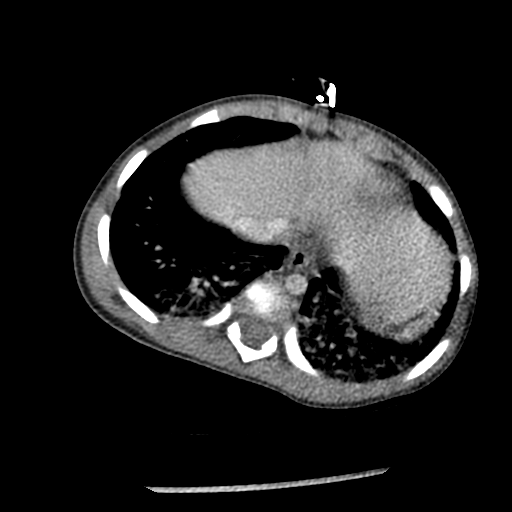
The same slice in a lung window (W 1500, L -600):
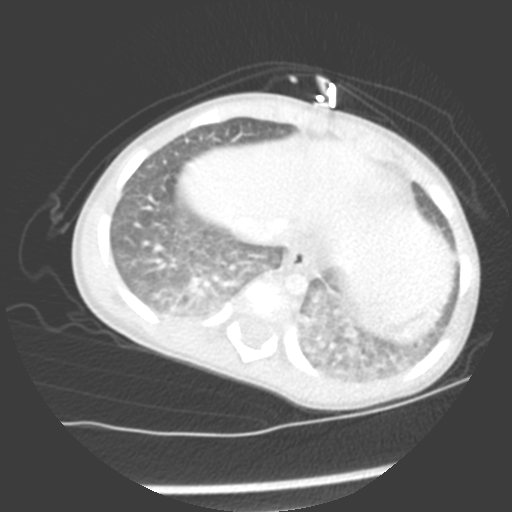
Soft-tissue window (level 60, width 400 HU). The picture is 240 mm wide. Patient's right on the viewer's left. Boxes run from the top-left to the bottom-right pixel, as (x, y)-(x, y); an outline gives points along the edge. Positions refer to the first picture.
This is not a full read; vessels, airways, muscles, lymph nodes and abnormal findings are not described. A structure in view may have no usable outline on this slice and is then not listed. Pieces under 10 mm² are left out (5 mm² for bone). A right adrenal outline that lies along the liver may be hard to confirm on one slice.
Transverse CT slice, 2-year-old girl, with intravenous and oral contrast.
Outlined structures:
| Label | Position |
|---|---|
| Vertebral canal | (240, 316)-(271, 346) |
| Right lung | outline (238, 114) (284, 120) (294, 124) (298, 130) (285, 141) (218, 151) (197, 160) (186, 177) (187, 192) (200, 212) (234, 232) (258, 242) (285, 246) (287, 260) (277, 271) (254, 281) (238, 296) (205, 317) (161, 315) (130, 292) (114, 269) (109, 247) (112, 204) (123, 184) (157, 145) (187, 128); area 46.4 cm² |
| Left lung | outline (325, 266) (335, 268) (342, 275) (348, 295) (367, 326) (402, 340) (417, 336) (431, 325) (446, 300) (456, 272) (459, 300) (448, 332) (422, 359) (388, 379) (358, 383) (324, 375) (310, 364) (302, 352) (297, 310) (308, 280); outline (418, 184) (427, 191) (436, 205) (448, 219) (453, 229) (456, 240) (455, 250) (452, 251) (448, 248) (443, 240) (422, 219) (413, 207) (410, 201) (409, 189) (410, 186); area 23.9 cm² |
| Heart | (360, 166)-(393, 194); area 1.7 cm² |
| Esophagus | (285, 240)-(319, 273); area 2.1 cm² |
| Liver | outline (292, 138) (324, 140) (354, 150) (361, 161) (359, 190) (369, 196) (399, 195) (441, 237) (448, 263) (448, 294) (444, 303) (429, 303) (397, 324) (388, 334) (380, 333) (362, 319) (347, 275) (332, 261) (323, 241) (310, 230) (298, 227) (274, 241) (254, 243) (206, 218) (187, 199) (183, 189) (184, 176) (197, 159) (215, 152); area 57.0 cm² |
| Spleen | outline (433, 306) (441, 306) (442, 309) (426, 328) (411, 338) (402, 340) (395, 339) (393, 333) (396, 329) (411, 318); area 1.7 cm² |
| Bone | (97, 215)-(109, 261); (118, 151)-(146, 186); outline (121, 289) (133, 295) (146, 306) (157, 320) (152, 323) (144, 319) (131, 308) (120, 293); (192, 109)-(219, 125); (207, 304)-(230, 324); outline (234, 322) (239, 327) (239, 340) (243, 345) (253, 350) (260, 350) (262, 345) (274, 336) (276, 338) (275, 349) (269, 355) (249, 361) (244, 361) (242, 359) (242, 356) (228, 336) (228, 327); (247, 284)-(271, 311); outline (292, 327) (295, 328) (296, 331) (296, 341) (299, 350) (313, 372) (301, 369) (288, 356) (284, 338) (289, 329); outline (444, 340) (448, 342) (448, 345) (435, 362) (421, 374) (409, 379) (408, 376) (416, 365); (429, 186)-(452, 215); (460, 256)-(471, 291) |
| Body surface (skin) | outline (246, 94) (276, 95) (313, 101) (322, 106) (333, 104) (410, 144) (432, 163) (448, 184) (475, 251) (477, 288) (469, 327) (458, 352) (443, 372) (425, 387) (362, 407) (323, 409) (303, 405) (265, 387) (148, 347) (109, 325) (85, 300) (74, 270) (74, 237) (81, 213) (107, 170) (131, 144) (167, 120) (207, 102) |